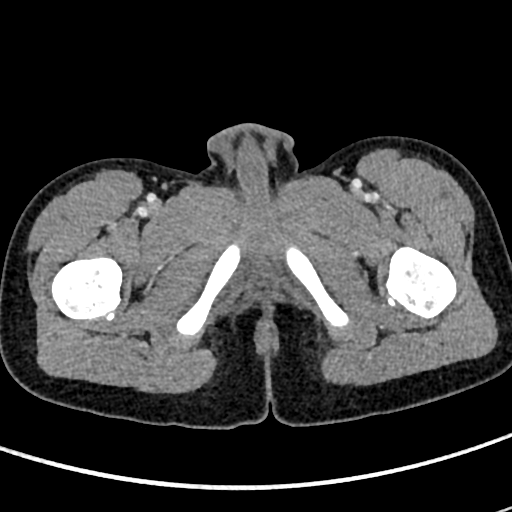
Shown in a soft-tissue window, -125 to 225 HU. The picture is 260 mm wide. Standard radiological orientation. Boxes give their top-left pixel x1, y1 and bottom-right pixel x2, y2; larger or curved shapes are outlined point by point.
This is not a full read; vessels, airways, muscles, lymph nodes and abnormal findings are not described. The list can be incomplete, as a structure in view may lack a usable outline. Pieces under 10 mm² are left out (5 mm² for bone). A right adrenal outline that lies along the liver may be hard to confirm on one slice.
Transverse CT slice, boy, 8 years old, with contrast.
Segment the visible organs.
Gonad (testis) at x1=208 y1=130 x2=233 y2=150; 1.1 cm². Right proximal femur: outline [99, 257, 111, 258, 121, 270, 118, 306, 94, 318, 74, 319, 65, 315, 58, 308, 52, 296, 51, 285, 55, 276, 64, 266, 73, 261]; 9.3 cm². Left proximal femur at outline [404, 246, 414, 248, 441, 262, 454, 277, 455, 295, 450, 303, 434, 317, 428, 318, 410, 311, 388, 291, 386, 283, 389, 277, 390, 258, 397, 249]; 9.3 cm². The other bones are at x1=107 y1=312 x2=113 y2=320; outline [231, 245, 236, 246, 239, 250, 239, 260, 235, 269, 214, 297, 201, 327, 193, 334, 181, 333, 177, 328, 178, 321, 198, 301, 204, 291, 214, 266, 221, 255]; outline [290, 248, 295, 248, 307, 258, 326, 293, 347, 316, 347, 322, 345, 324, 341, 326, 333, 325, 326, 318, 314, 297, 289, 266, 287, 262, 287, 251]; x1=388 y1=297 x2=394 y2=305. Skin surface at outline [243, 123, 261, 124, 283, 132, 291, 140, 299, 158, 306, 163, 318, 162, 355, 141, 385, 135, 424, 140, 459, 160, 485, 193, 510, 246, 510, 371, 435, 403, 317, 427, 294, 427, 275, 421, 227, 430, 143, 425, 54, 405, 22, 388, 1, 366, 1, 256, 20, 215, 34, 195, 60, 174, 86, 162, 105, 158, 138, 158, 174, 168, 195, 169, 206, 158, 205, 142, 210, 135].